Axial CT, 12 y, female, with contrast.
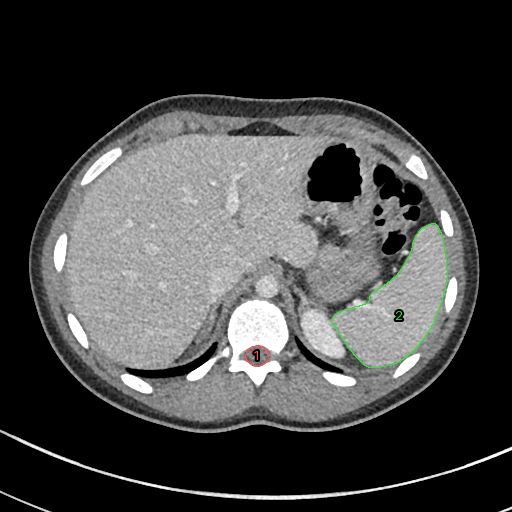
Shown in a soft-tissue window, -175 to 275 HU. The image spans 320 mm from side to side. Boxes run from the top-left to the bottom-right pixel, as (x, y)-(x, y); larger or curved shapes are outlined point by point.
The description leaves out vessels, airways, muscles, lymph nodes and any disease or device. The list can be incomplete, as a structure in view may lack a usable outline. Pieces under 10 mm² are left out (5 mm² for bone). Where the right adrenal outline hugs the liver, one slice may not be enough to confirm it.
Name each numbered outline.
1: vertebral canal
2: spleen
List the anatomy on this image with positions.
| Label | Position |
|---|---|
| Vertebral canal | outline (256, 345) (264, 347) (268, 352) (268, 360) (261, 365) (253, 365) (248, 362) (245, 357) (246, 351) (252, 346) |
| Right lung | outline (207, 352) (210, 353) (203, 362) (184, 373) (179, 373) (176, 375) (165, 375) (162, 377) (152, 377) (143, 374) (138, 374) (136, 372) (169, 370) (171, 368) (185, 366) (197, 360) |
| Left lung | outline (304, 350) (306, 350) (312, 356) (327, 365) (328, 367) (323, 367) (314, 362) (307, 357) (304, 353) |
| Liver | outline (192, 134) (335, 136) (322, 143) (306, 159) (300, 174) (300, 206) (282, 240) (268, 256) (209, 304) (197, 331) (180, 355) (160, 367) (123, 365) (98, 347) (74, 307) (67, 280) (72, 224) (84, 195) (110, 166) (146, 146) |
| Spleen | outline (431, 223) (435, 223) (441, 232) (447, 267) (445, 290) (435, 320) (423, 340) (406, 357) (391, 365) (368, 367) (349, 349) (331, 319) (337, 312) (366, 303) (372, 292) (394, 277) (406, 261) (418, 231) |
| Stomach | outline (337, 139) (357, 145) (365, 160) (377, 274) (371, 283) (353, 296) (329, 305) (312, 294) (305, 274) (322, 244) (345, 246) (348, 236) (335, 223) (307, 208) (303, 176) (312, 156) |
| Pancreas | outline (297, 220) (302, 220) (312, 227) (316, 231) (318, 236) (317, 252) (304, 269) (300, 269) (292, 265) (277, 252) (278, 248) |
| Large bowel | outline (375, 159) (384, 160) (400, 170) (423, 192) (420, 219) (412, 229) (406, 247) (394, 258) (384, 257) (377, 249) (373, 238) (370, 166) |
| Right adrenal | outline (220, 298) (222, 300) (215, 312) (215, 321) (209, 335) (205, 340) (196, 343) (194, 340) (204, 324) (213, 304) |
| Left adrenal | outline (294, 284) (297, 284) (312, 300) (326, 307) (327, 309) (323, 310) (314, 306) (305, 305) (299, 315) (298, 306) (300, 297) (292, 288) |
| Left kidney | outline (308, 308) (317, 309) (325, 315) (343, 345) (345, 350) (345, 355) (343, 357) (329, 357) (318, 351) (308, 340) (300, 322) (302, 314) |
| Bone | outline (63, 234) (65, 234) (66, 236) (66, 254) (63, 265) (61, 269) (58, 271) (56, 269) (53, 259) (54, 248) (59, 237); outline (69, 314) (71, 314) (78, 321) (85, 333) (88, 343) (87, 347) (84, 347) (73, 334) (68, 323); outline (116, 148) (119, 148) (121, 153) (91, 181) (82, 184) (81, 181) (91, 166) (104, 154); outline (123, 374) (129, 374) (138, 377) (147, 383) (152, 390) (149, 393) (144, 393) (130, 387) (122, 380) (121, 376); outline (215, 357) (218, 357) (202, 377) (197, 380) (189, 380) (187, 378) (189, 373); (221, 348)-(229, 356); outline (256, 299) (264, 300) (278, 308) (287, 327) (287, 340) (278, 353) (263, 345) (256, 344) (239, 354) (240, 360) (244, 360) (252, 366) (260, 366) (273, 360) (279, 364) (280, 370) (277, 372) (269, 371) (258, 385) (243, 370) (230, 371) (233, 352) (228, 339) (228, 327) (234, 311) (243, 303); outline (325, 372) (349, 376) (355, 380) (355, 383) (350, 386) (338, 386) (329, 382) (324, 377) (323, 374); outline (416, 353) (419, 354) (417, 361) (407, 371) (397, 377) (394, 377) (393, 375) (399, 365) (406, 358); outline (412, 155) (417, 156) (421, 160) (427, 174) (427, 177) (425, 179) (415, 174) (406, 166) (406, 163); (440, 210)-(453, 236); outline (452, 278) (455, 278) (457, 284) (456, 298) (449, 311) (446, 311) (445, 293) (449, 281) |
| Body surface (skin) | outline (184, 94) (349, 100) (391, 118) (436, 161) (455, 188) (471, 221) (477, 243) (479, 281) (473, 312) (459, 347) (445, 368) (419, 393) (376, 417) (340, 429) (295, 431) (250, 425) (200, 433) (154, 423) (109, 404) (84, 386) (63, 364) (42, 327) (30, 285) (28, 260) (38, 218) (66, 173) (99, 139) (140, 108) (163, 98) |